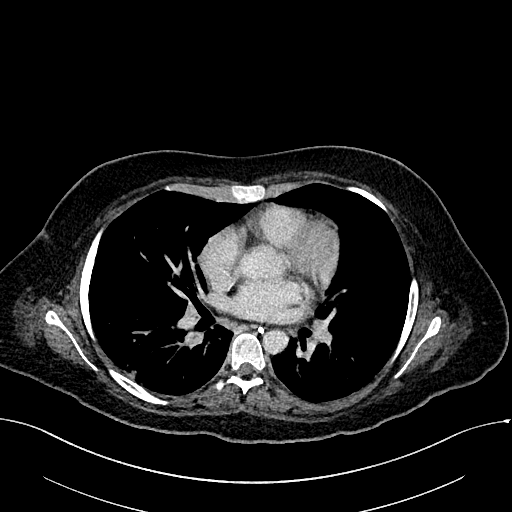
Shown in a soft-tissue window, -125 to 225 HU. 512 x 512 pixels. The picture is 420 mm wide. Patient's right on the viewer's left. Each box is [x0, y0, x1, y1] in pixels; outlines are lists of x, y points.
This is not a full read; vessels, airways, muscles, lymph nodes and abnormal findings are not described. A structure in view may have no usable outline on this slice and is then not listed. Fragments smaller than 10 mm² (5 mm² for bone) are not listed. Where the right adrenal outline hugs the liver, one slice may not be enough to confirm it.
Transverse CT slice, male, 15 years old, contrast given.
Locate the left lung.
Outline 309,184 325,184 353,192 378,206 393,225 409,268 405,318 390,355 364,385 346,395 324,401 310,401 297,395 276,374 272,365 272,360 284,354 292,340 295,342 295,356 306,362 312,360 320,344 331,352 334,337 328,327 338,309 332,307 324,317 317,316 316,311 348,290 343,287 333,293 331,289 340,262 338,224 317,209 286,205 276,200; [299, 329, 308, 340].
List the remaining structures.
- Spinal canal: [239, 363, 252, 375]
- Right lung: outline 161,190 213,202 250,206 240,217 209,236 195,260 190,247 185,247 194,298 164,280 187,304 183,314 169,327 182,330 183,340 177,339 161,345 161,348 177,346 177,352 180,348 191,350 201,344 206,332 197,328 202,310 213,319 208,327 210,330 217,325 231,333 219,368 204,383 186,393 155,391 137,379 138,371 128,363 124,367 117,365 102,348 90,316 88,293 103,234 129,208 with a hole 164,253 176,265 182,257 184,268 179,278 171,278 171,268 163,258 with a hole 152,326 159,329 146,336 131,333 134,329 with a hole 207,340 210,341 210,344 203,356 203,347; [196, 266, 205, 288]
- Heart: outline 265,202 315,210 330,218 337,227 337,265 321,303 313,316 302,323 273,325 246,320 214,307 206,299 209,287 198,261 199,254 213,235
- Esophagus: [249, 323, 269, 338]
- Bones: outline 50,310 57,315 60,321 75,340 85,358 96,368 95,369 82,357 72,339 62,328 55,324 49,324 45,320 45,315; outline 98,234 99,238 89,277 89,284 87,287 87,308 91,333 93,336 92,337 86,327 81,311 80,282 88,252; outline 111,370 137,384 151,396 165,403 154,403 146,401 134,395 116,381 110,373; [217, 382, 222, 388]; outline 232,376 238,377 246,381 260,378 262,382 260,384 249,387 244,393 237,384 227,381; [231, 334, 264, 369]; [232, 186, 264, 201]; outline 350,188 358,188 364,190 380,201 385,208 384,209 367,197 356,191 351,190; outline 436,317 438,317 440,320 439,329 435,334 426,338 419,345 403,371 396,377 395,376 411,357 417,345 426,334 431,321; outline 414,281 417,285 418,294 416,312 409,333 396,355 396,350 400,343 404,324 406,321 406,315 408,312 410,288
- Skin surface: outline 310,146 351,146 388,156 422,178 439,197 497,289 510,321 510,342 505,352 480,379 437,395 400,417 359,433 291,443 233,443 213,435 169,435 131,427 105,417 30,377 0,366 0,269 34,239 62,197 89,171 117,158 153,150 246,157